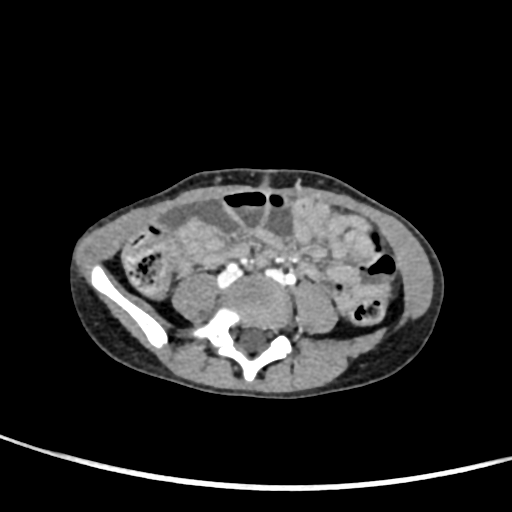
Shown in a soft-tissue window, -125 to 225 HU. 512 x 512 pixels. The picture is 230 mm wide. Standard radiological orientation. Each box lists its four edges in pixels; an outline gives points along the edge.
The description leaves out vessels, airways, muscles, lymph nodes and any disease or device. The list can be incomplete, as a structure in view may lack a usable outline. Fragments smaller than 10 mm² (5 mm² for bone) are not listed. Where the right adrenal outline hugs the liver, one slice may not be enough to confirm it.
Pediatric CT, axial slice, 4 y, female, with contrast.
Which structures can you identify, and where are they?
[{"structure": "small bowel", "location": ["outline (243, 190) (266, 190) (314, 198) (340, 212) (367, 218) (372, 223) (367, 237) (374, 253) (388, 252) (397, 264) (400, 276) (397, 294) (393, 298) (365, 295) (356, 299) (342, 316) (331, 294) (304, 272) (298, 258) (293, 255) (279, 255) (259, 268) (253, 258) (237, 257) (213, 269) (200, 269) (176, 279) (176, 273) (183, 265) (177, 238) (167, 225) (152, 218) (175, 206)"], "area": "area 32.7 cm²"},
{"structure": "large bowel", "location": ["outline (152, 223) (164, 226) (172, 233) (181, 258) (180, 265) (173, 272) (171, 290) (162, 300) (152, 299) (139, 292) (126, 277) (121, 264) (121, 251) (126, 242) (142, 227)", "outline (367, 297) (380, 297) (388, 300) (389, 304) (384, 317) (379, 322) (370, 325) (356, 326) (351, 324) (347, 320) (347, 316) (353, 305) (357, 301)", "left=370, top=229, right=384, bottom=252"], "area": "area 9.3 cm²"},
{"structure": "bone", "location": ["outline (96, 266) (98, 266) (103, 271) (110, 283) (123, 297) (159, 324) (166, 335) (166, 341) (161, 346) (157, 347) (153, 345) (132, 316) (114, 300) (98, 290) (93, 285) (92, 271)", "outline (222, 309) (234, 312) (238, 316) (237, 321) (228, 328) (228, 333) (232, 339) (233, 347) (249, 361) (258, 358) (279, 336) (285, 337) (289, 342) (291, 348) (289, 352) (284, 357) (272, 360) (263, 365) (250, 381) (247, 380) (244, 376) (244, 370) (238, 361) (232, 357) (219, 353) (218, 351) (220, 348) (212, 343) (208, 337) (201, 337) (195, 334) (197, 330) (206, 326)"]},
{"structure": "body surface (skin)", "location": ["outline (230, 168) (303, 169) (332, 176) (394, 211) (424, 237) (441, 268) (443, 298) (427, 341) (410, 362) (395, 373) (360, 387) (312, 397) (272, 399) (209, 393) (153, 377) (119, 363) (95, 344) (77, 315) (70, 289) (70, 261) (81, 235) (107, 214) (191, 175)"]}]